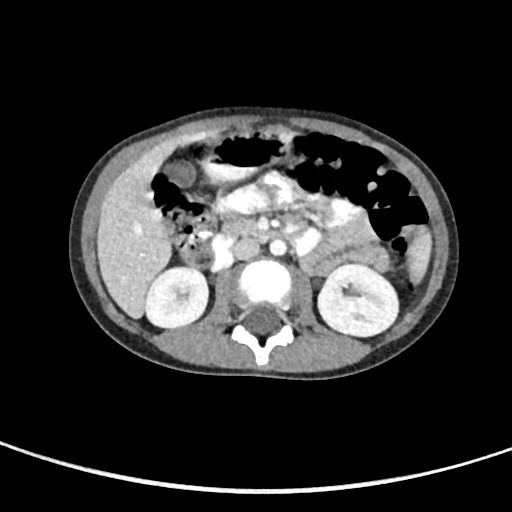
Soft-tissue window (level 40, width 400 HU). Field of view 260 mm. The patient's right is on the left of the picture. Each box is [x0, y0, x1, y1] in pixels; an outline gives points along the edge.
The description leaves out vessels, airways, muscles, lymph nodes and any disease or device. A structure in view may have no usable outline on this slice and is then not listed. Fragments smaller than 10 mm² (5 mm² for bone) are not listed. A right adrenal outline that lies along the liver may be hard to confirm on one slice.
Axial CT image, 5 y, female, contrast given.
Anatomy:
Liver: outline 222,127 224,129 174,149 149,178 151,201 167,231 171,255 147,286 142,315 133,319 115,303 100,273 97,229 105,196 127,167 157,145. Right kidney: outline 176,267 195,269 203,276 207,285 207,301 202,313 191,322 178,327 160,327 153,324 146,314 146,298 153,282 167,270. The large intestine is at outline 157,172 165,174 174,184 201,202 215,217 216,230 208,241 211,262 206,270 185,263 177,253 168,228 156,208 150,188 150,180; [187, 143, 207, 158]; outline 312,131 336,134 378,148 390,165 409,178 412,189 427,208 429,224 412,236 402,268 397,266 389,248 373,230 362,208 340,196 303,191 282,173 298,156 293,146 294,135; [405, 280, 415, 291]. Gallbladder at [164, 160, 196, 187]. Stomach: outline 264,127 283,128 291,132 291,145 296,156 294,160 275,163 245,179 229,183 211,183 204,177 202,173 204,158 218,140 237,132. The duodenum is at [210, 232, 238, 273]; [252, 230, 295, 245]. Small intestine: outline 270,171 288,179 304,194 341,199 359,208 388,253 387,271 378,271 367,263 352,262 340,264 325,275 305,273 295,249 297,234 304,228 316,229 319,226 298,205 225,219 211,210 210,204 215,198 247,186. Pancreas: [221, 218, 258, 235]. The left kidney is at outline 349,264 365,266 375,271 395,291 398,302 397,314 391,324 380,332 368,336 344,333 332,328 320,313 318,296 324,282 333,271. The spleen is at [407, 232, 430, 285]. Bones: outline 239,325 257,340 257,343 261,348 263,348 266,345 266,342 270,337 277,334 286,325 288,325 291,329 292,340 284,346 275,345 270,350 266,363 258,364 256,362 256,356 252,349 248,345 240,343 232,338 234,329; [240, 260, 290, 303]. The skin surface is at outline 240,104 312,108 350,118 409,149 441,184 451,205 457,230 455,282 436,320 397,355 369,369 329,379 192,373 166,367 132,353 112,339 87,310 70,268 69,230 76,197 94,164 111,147 146,128 190,112.